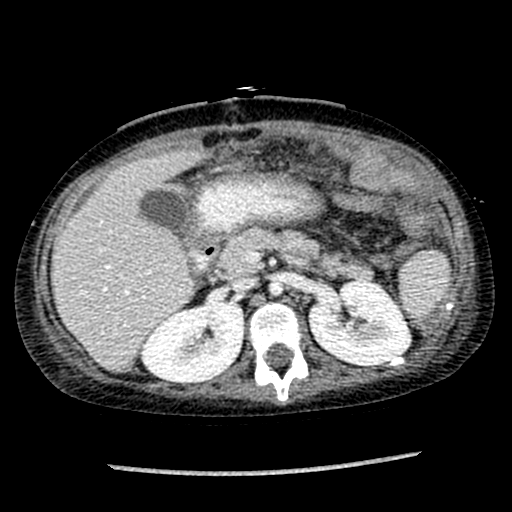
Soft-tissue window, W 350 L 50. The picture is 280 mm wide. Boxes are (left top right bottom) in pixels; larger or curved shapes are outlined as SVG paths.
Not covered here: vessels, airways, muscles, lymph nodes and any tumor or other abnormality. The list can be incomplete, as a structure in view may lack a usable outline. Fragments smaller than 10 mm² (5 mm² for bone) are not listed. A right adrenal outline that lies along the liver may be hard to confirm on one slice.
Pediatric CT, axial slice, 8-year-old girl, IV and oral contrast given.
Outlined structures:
[{"structure": "liver", "location": ["outline M182 149H198L205 155L201 161L169 180L144 189L135 200L134 210L149 225L178 238L196 291L188 301L147 332L129 371L113 373L89 354L58 313L51 281L56 244L68 221L111 171L150 156Z"]},
{"structure": "gallbladder", "location": ["(137 188 189 233)"]},
{"structure": "right kidney", "location": ["outline M217 302H234L243 314L241 346L230 365L212 378L193 383L163 379L151 372L141 359L142 347L151 333L178 311Z"]},
{"structure": "duodenum", "location": ["(185 230 220 276)"]},
{"structure": "stomach", "location": ["outline M250 172L282 173L302 179L324 197L323 216L313 223L293 227L248 225L222 235L204 232L194 212V199L200 187L226 174Z"]},
{"structure": "pancreas", "location": ["outline M251 227L267 228L275 232H301L329 251L349 254L356 261L369 265L374 276L372 279L341 276L333 278L308 265L287 259L276 249L269 248L261 253L263 269L260 272L221 279L217 276L215 267L224 246L233 236Z"]},
{"structure": "spinal canal", "location": ["(264 342 291 367)"]},
{"structure": "left kidney", "location": ["outline M353 281L371 282L383 289L399 310L411 337L406 350L378 365L359 366L336 357L318 343L310 327V309L314 305L335 301L341 293L340 288Z"]},
{"structure": "spleen", "location": ["outline M428 249L439 250L446 256L449 262L450 275L443 296L432 312L420 323L412 319L402 305L399 273L403 264L414 253Z"]},
{"structure": "bones", "location": ["outline M267 304H280L293 313L297 324V333L299 334L297 347L307 366L305 377H294L291 380L287 397L284 400L278 399L276 389L271 382L259 385L255 378L257 351L251 337V321L254 314Z with a hole M275 341H281L295 350L292 366L282 379L275 372L269 370L261 357L267 347Z", "(391 357 403 365)"]},
{"structure": "skin surface", "location": ["outline M249 95L315 98L364 112L405 132L451 170L475 205L489 245L494 305L483 341L458 370L434 385L379 403L329 411L207 419L110 409L66 395L44 376L32 360L16 320V266L36 212L56 182L80 156L127 122L182 104Z"]}]